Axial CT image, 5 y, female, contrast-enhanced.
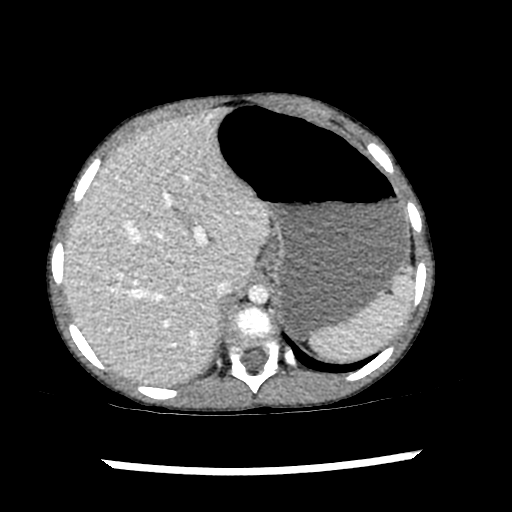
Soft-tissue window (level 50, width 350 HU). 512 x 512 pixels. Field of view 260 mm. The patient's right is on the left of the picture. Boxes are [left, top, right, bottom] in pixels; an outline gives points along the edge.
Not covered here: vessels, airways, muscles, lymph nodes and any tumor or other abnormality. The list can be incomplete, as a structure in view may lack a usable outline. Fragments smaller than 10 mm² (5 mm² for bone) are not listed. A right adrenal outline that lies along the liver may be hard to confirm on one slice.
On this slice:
| Structure | Location |
|---|---|
| Liver | outline 222,107 227,111 215,128 216,151 227,169 264,209 269,221 268,235 259,248 251,275 240,287 236,288 222,279 214,286 219,300 218,331 212,352 201,370 176,384 133,379 102,361 70,311 64,291 70,224 103,163 123,142 169,120; 98.7 cm² |
| Stomach | outline 245,103 258,103 306,118 349,139 390,179 407,213 410,243 400,268 359,310 304,339 290,335 278,303 272,269 279,256 279,243 272,217 260,199 231,169 218,147 217,131 221,122 232,108; 69.6 cm² |
| Spinal canal | [242, 346, 266, 370] |
| Pancreas | [263, 239, 277, 262] |
| Left lung | outline 291,343 294,344 309,357 325,364 345,365 354,364 362,361 363,363 360,366 349,371 321,371 318,369 313,369 303,364 296,357; 1.6 cm² |
| Spleen | outline 407,264 411,264 414,271 414,301 405,327 394,339 377,351 356,359 329,359 314,351 310,344 312,335 337,326 364,310; 12.0 cm² |
| Bones | [51, 244, 64, 283]; outline 71,325 74,325 79,330 103,366 102,368 94,365 80,351 71,336 69,329; outline 97,159 99,160 99,166 95,175 82,197 77,201 75,200 74,194 79,181 86,170; [138, 386, 176, 399]; outline 272,342 277,346 277,367 274,373 267,377 254,392 243,380 233,375 231,356 232,354 238,355 239,361 245,368 245,372 248,375 259,375 264,370 264,366 269,357 270,349 266,344; [238, 308, 269, 335]; [285, 350, 294, 363]; outline 388,348 391,348 392,352 389,357 379,367 361,378 355,380 350,380 347,378 351,374 361,369; [368, 143, 392, 172]; [407, 203, 421, 231]; [414, 263, 426, 304] |
| Skin surface | outline 265,93 296,94 325,102 361,122 389,149 413,188 429,229 435,274 425,320 407,352 387,373 359,393 335,403 288,409 174,412 131,401 103,385 80,365 66,347 54,322 46,285 46,262 62,204 92,150 128,117 159,104 186,98 |